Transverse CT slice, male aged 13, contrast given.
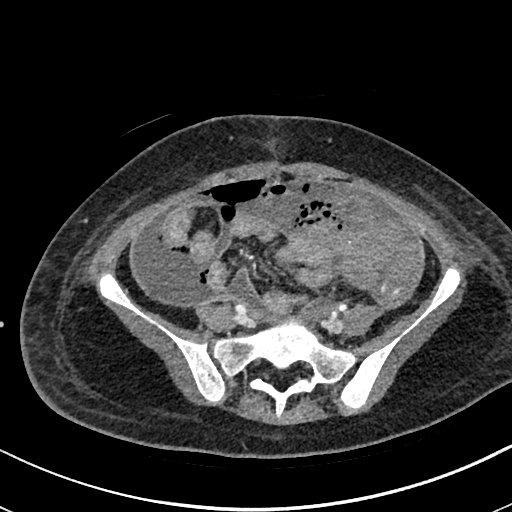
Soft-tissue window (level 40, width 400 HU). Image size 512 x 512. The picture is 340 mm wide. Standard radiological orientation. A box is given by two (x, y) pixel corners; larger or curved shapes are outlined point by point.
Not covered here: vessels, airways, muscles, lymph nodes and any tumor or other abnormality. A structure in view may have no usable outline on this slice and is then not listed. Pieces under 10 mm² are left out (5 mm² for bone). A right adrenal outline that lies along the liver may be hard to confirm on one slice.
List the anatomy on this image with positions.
Small intestine: outline (184, 209) (191, 209) (195, 212) (187, 231) (187, 240) (192, 238) (200, 229) (204, 229) (212, 233) (213, 243) (211, 251) (204, 259) (200, 261) (196, 259) (190, 246) (184, 243) (174, 245) (168, 240) (166, 235) (166, 227) (169, 220) (179, 211); (209, 262)-(226, 289); (235, 219)-(276, 241); (265, 291)-(306, 312); (277, 238)-(333, 287); 22.3 cm²
Bones: outline (107, 274) (114, 279) (129, 302) (145, 316) (154, 320) (182, 340) (206, 345) (206, 352) (223, 382) (223, 393) (219, 399) (212, 401) (203, 395) (198, 388) (182, 350) (164, 330) (156, 324) (150, 323) (132, 309) (102, 294) (100, 290) (100, 280); outline (290, 323) (302, 326) (321, 345) (351, 354) (355, 359) (337, 380) (319, 381) (309, 391) (290, 394) (278, 415) (276, 399) (266, 391) (252, 387) (251, 382) (259, 379) (283, 393) (300, 380) (309, 383) (315, 375) (312, 365) (304, 359) (297, 359) (279, 367) (266, 357) (258, 356) (229, 376) (215, 357) (214, 349) (220, 340) (248, 337); outline (449, 269) (455, 270) (459, 275) (459, 281) (455, 289) (395, 343) (384, 360) (364, 403) (355, 408) (346, 405) (341, 398) (342, 392) (354, 377) (362, 362) (369, 355) (391, 343) (424, 313) (431, 305)
Skin surface: outline (237, 114) (316, 116) (363, 128) (441, 170) (510, 225) (510, 385) (422, 431) (354, 451) (297, 459) (248, 459) (154, 449) (96, 433) (53, 411) (33, 387) (20, 347) (20, 314) (24, 297) (49, 243) (70, 215) (142, 150) (192, 124)